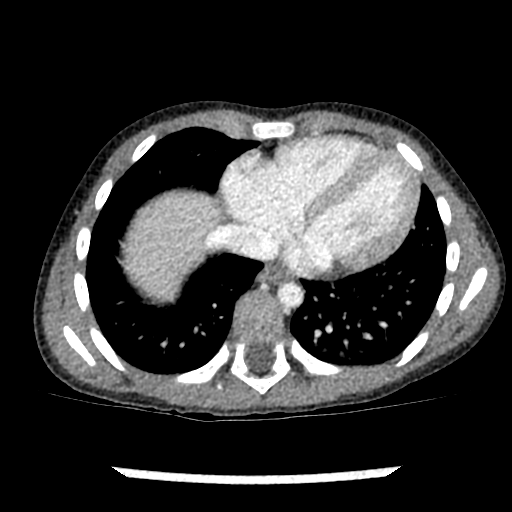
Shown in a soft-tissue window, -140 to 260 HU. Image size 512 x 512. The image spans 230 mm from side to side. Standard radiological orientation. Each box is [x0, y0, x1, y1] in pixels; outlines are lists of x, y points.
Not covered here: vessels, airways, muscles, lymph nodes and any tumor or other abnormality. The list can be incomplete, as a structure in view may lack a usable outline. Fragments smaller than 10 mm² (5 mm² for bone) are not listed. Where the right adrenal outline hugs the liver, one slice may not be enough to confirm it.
CT, axial slice, female, 5 years old, contrast-enhanced.
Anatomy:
Right lung: outline 188,128 212,130 231,140 242,140 252,145 225,165 213,187 195,181 171,183 150,193 131,210 119,234 114,236 117,245 111,254 130,298 120,298 112,304 117,307 131,301 148,308 150,313 170,315 180,307 190,281 221,256 228,254 253,260 261,263 261,268 249,286 238,293 229,306 223,306 229,314 229,326 221,344 204,363 190,369 151,371 123,357 104,334 90,298 88,255 94,227 118,181 157,142 with a hole 213,300 218,303 213,328 209,306 with a hole 196,320 203,323 209,335 207,340 191,335 with a hole 164,331 170,337 170,343 164,358 156,364 161,356 157,343 163,338. The liver is at outline 182,189 210,196 221,207 223,220 204,237 204,257 182,280 177,296 167,302 156,302 140,292 129,279 122,257 124,242 136,214 147,202 160,194. The heart is at outline 312,136 352,137 390,148 411,167 420,186 415,217 394,251 371,267 330,280 300,275 267,248 237,237 228,223 219,187 222,174 243,154 268,144. Spinal canal: [244, 342, 276, 372]. Esophagus at [256, 262, 286, 284]. Left lung: outline 424,187 435,203 445,240 441,286 423,324 403,339 391,342 388,332 400,331 386,319 374,318 383,333 383,340 379,341 370,329 363,327 363,322 367,309 377,312 379,308 375,302 382,300 386,294 380,290 371,296 368,303 364,303 359,300 362,295 355,285 349,288 346,295 338,291 339,286 343,280 365,272 371,272 378,280 387,275 389,260 416,229. Bones at outline 64,326 68,326 78,337 93,358 95,362 93,365 90,365 68,343 63,334; [74, 273, 88, 310]; [76, 228, 90, 259]; outline 92,328 97,330 110,346 122,365 122,370 115,367 96,347 90,334; [95, 180, 111, 209]; [132, 135, 155, 160]; outline 224,345 227,347 229,353 227,359 208,380 200,383 184,383 177,380 177,378 182,374 196,370 208,363; outline 280,343 283,346 285,360 289,366 289,369 280,379 263,393 260,393 232,373 231,368 235,359 237,345 243,344 243,360 247,368 244,375 246,377 253,377 257,379 273,376 276,373 273,369 273,365 276,360 275,349 276,345; [253, 122, 293, 138]; outline 294,340 311,356 322,362 330,364 339,370 336,373 327,375 310,372 292,353 291,348 292,342; [397, 143, 422, 170]; [397, 332, 427, 365]; [436, 283, 453, 315]; [437, 197, 451, 224]; [446, 242, 460, 271]; [459, 267, 487, 310]. Skin surface at outline 198,101 225,101 261,107 343,102 381,110 423,133 472,194 495,236 505,263 505,292 482,337 452,363 388,396 306,413 277,413 239,419 162,413 115,405 80,393 63,383 41,355 33,321 40,270 62,213 92,161 115,135 151,113.